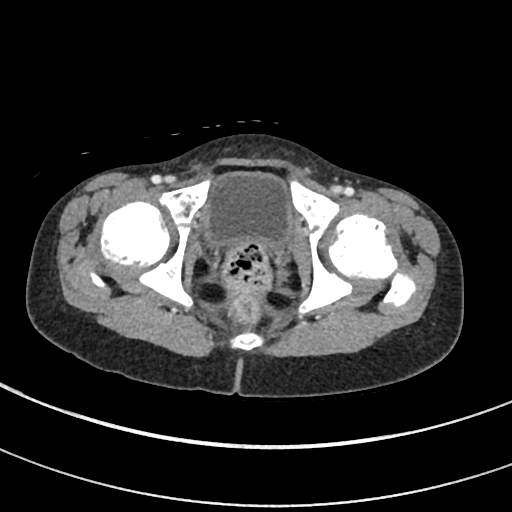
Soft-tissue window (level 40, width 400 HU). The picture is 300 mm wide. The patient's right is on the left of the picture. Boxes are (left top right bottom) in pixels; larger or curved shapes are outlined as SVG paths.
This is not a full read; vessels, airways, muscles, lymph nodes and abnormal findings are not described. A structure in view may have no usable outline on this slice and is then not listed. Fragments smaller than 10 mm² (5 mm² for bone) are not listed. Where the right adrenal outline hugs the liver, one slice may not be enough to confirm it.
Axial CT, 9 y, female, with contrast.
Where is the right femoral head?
At (90 272 104 287); outline M132 202H145L154 206L161 213L169 237V243L162 257L144 267L109 260L103 255L101 248V231L108 215Z.
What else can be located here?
- Urinary bladder: outline M229 171L267 172L279 176L285 182L291 211L290 234L285 242L271 244L252 238L213 242L206 237L204 217L212 185L219 176Z
- Rectum: outline M248 240L259 242L263 246L273 273L272 287L268 293L261 319L255 325H241L231 319L229 314L230 292L220 276V265L226 250L234 244Z
- Left femoral head: outline M355 214L368 215L386 226L399 271L415 284L413 294L397 307L391 301H383L392 284L388 278L347 277L330 259L328 246L337 224Z
- Other bones: outline M205 181L208 183L205 200L194 212L191 219L184 224L188 229V233L181 261L180 280L183 290L191 301L189 305H185L144 284L140 278L143 274L167 262L176 253L180 242L179 226L167 206L161 202L162 195L166 192H172Z; (234 334 260 349); outline M293 182L326 197L337 205L338 210L319 237L315 250L323 267L351 287L349 293L335 301L303 312L300 308L309 296L314 280L310 236L318 227H310L305 217L295 207L291 189Z
- Skin surface: outline M240 132H261L295 142L338 166L402 188L439 215L457 244L463 271L461 329L456 342L440 361L403 381L364 391L319 397H243L169 389L134 381L73 357L38 332L26 308L30 257L44 218L64 194L98 172L167 160L213 138Z